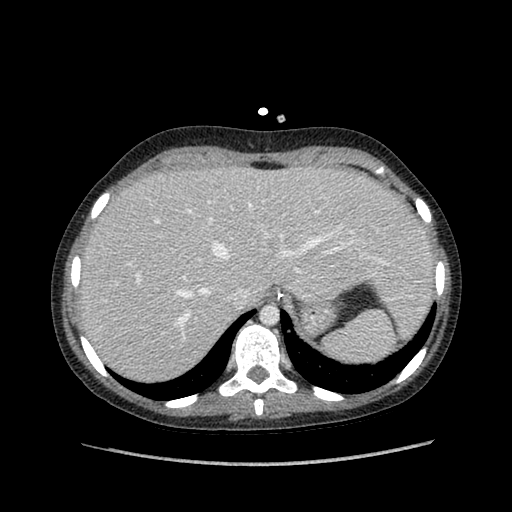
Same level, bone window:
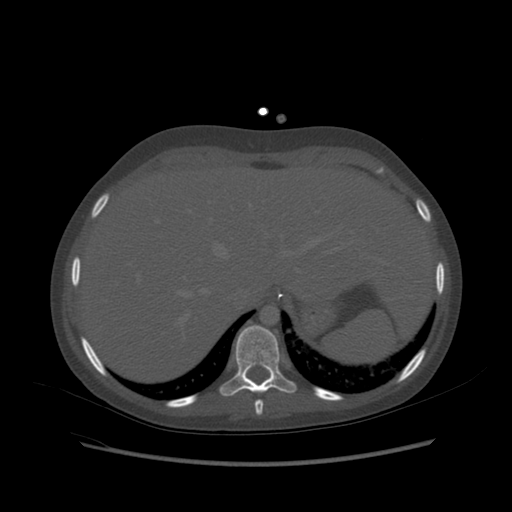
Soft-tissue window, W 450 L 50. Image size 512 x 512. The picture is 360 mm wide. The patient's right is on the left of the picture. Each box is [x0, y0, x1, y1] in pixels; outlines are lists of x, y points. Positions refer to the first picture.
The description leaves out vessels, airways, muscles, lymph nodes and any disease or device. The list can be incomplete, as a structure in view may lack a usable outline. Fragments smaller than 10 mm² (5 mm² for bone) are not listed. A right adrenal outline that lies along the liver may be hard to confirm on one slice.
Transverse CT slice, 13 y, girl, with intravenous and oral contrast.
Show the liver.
Outline 208,168 330,169 361,176 393,194 422,228 433,260 431,297 415,328 405,339 401,338 392,314 368,283 328,299 306,303 283,284 274,282 254,304 233,319 206,353 183,373 162,381 142,382 125,377 107,366 86,334 81,309 84,261 98,223 109,207 136,182 167,172.
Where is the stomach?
At [298, 299, 341, 338].
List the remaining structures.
- Spinal canal: [249, 366, 266, 382]
- Right lung: outline 243,316 247,317 233,336 227,360 222,371 201,390 180,397 156,399 143,395 124,383 124,381 129,381 138,384 160,384 183,376 196,367 225,332
- Left lung: [282, 313, 291, 330]; outline 430,315 433,320 427,337 401,369 386,382 357,393 333,391 310,382 295,367 284,339 286,334 293,332 312,350 343,366 374,366 411,342
- Esophagus: [268, 286, 286, 302]
- Spleen: outline 370,309 383,311 389,319 394,334 394,344 388,352 372,360 352,362 338,359 321,347 320,342 326,334 343,328 350,320
- Bones: [71, 257, 80, 286]; outline 83,337 88,341 101,361 106,373 105,375 102,375 91,364 85,354 81,342 81,339; outline 106,193 109,196 107,203 101,211 93,218 91,216 91,212 94,204 102,195; [167, 395, 195, 408]; outline 251,325 267,329 275,336 280,354 277,366 280,373 295,384 296,389 292,393 282,392 274,387 264,392 252,392 243,389 233,395 224,396 220,393 220,387 230,380 238,370 235,359 235,345 238,336 244,328 with a hole 257,363 269,372 269,376 259,384 246,376 247,371; [253, 399, 263, 415]; outline 316,387 335,393 342,398 340,400 335,401 323,400 315,395 314,388; outline 423,349 425,350 425,353 420,364 411,374 399,382 397,380 404,368; [416, 199, 430, 222]; [435, 262, 444, 294]
- Skin surface: outline 183,126 224,126 246,130 331,126 354,130 387,147 420,181 437,203 451,230 461,269 461,297 455,328 445,354 431,377 415,394 388,409 337,423 269,431 206,431 167,427 126,413 94,394 77,377 60,349 50,303 52,270 62,236 88,192 129,150 155,134